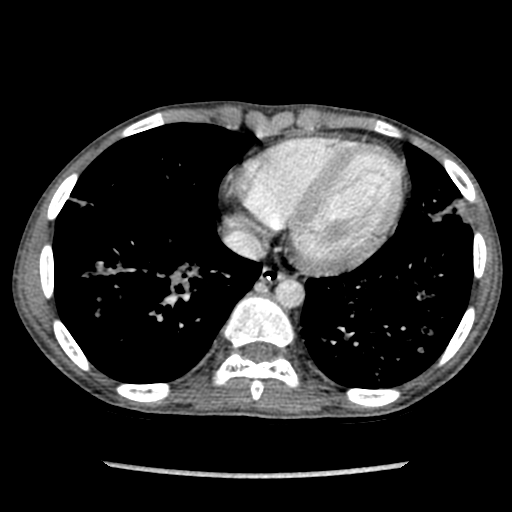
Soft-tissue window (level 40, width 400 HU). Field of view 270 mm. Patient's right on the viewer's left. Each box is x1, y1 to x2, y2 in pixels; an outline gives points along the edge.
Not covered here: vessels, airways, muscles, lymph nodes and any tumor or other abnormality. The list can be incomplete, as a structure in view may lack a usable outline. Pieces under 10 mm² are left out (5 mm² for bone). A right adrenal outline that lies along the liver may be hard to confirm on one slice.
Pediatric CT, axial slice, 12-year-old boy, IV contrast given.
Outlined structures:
Right lung: outline [182, 122, 212, 124, 255, 137, 219, 180, 214, 219, 220, 242, 234, 254, 259, 264, 261, 270, 253, 284, 234, 303, 207, 350, 184, 373, 168, 381, 121, 381, 101, 371, 86, 356, 58, 312, 54, 293, 53, 248, 56, 219, 68, 201, 80, 210, 86, 206, 94, 207, 92, 201, 71, 194, 83, 172, 105, 150, 129, 136] with a hole [112, 246, 120, 253, 124, 264, 137, 267, 138, 271, 119, 274, 115, 278, 91, 276, 87, 280, 79, 276, 85, 269, 92, 269, 97, 259, 112, 266, 117, 260] with a hole [184, 261, 199, 265, 204, 278, 192, 281, 198, 290, 188, 302, 179, 300, 173, 309, 164, 308, 157, 303, 168, 293, 169, 281, 157, 278, 155, 271, 170, 273] with a hole [211, 269, 228, 271, 232, 276, 228, 279, 219, 273, 211, 274] with a hole [98, 305, 102, 306, 104, 315, 95, 318, 93, 311] with a hole [151, 309, 162, 311, 164, 320, 157, 322, 149, 316, 147, 313]
Heart: outline [320, 132, 370, 136, 393, 145, 405, 160, 407, 187, 395, 225, 371, 255, 342, 273, 316, 276, 240, 246, 224, 227, 218, 195, 227, 173, 257, 148, 282, 138]
Vertebral canal: outline [257, 342, 265, 342, 271, 346, 272, 354, 268, 359, 264, 361, 254, 361, 248, 356, 248, 347, 251, 344]
Esophagus: outline [273, 260, 277, 261, 281, 265, 282, 276, 274, 283, 267, 283, 261, 280, 260, 275, 265, 265]
Left lung: outline [409, 146, 430, 156, 457, 189, 458, 194, 444, 207, 436, 211, 420, 211, 432, 224, 449, 215, 456, 216, 471, 229, 473, 272, 469, 297, 447, 344, 420, 373, 389, 387, 349, 387, 329, 377, 308, 350, 308, 338, 303, 335, 304, 326, 300, 322, 306, 299, 306, 282, 311, 278, 348, 274, 393, 236, 412, 197, 412, 177, 406, 161] with a hole [425, 255, 443, 274, 440, 278, 431, 276, 433, 271, 423, 262] with a hole [363, 277, 368, 288, 357, 290, 354, 286] with a hole [411, 287, 424, 288, 437, 297, 419, 302] with a hole [337, 325, 356, 332, 353, 338, 360, 343, 357, 348, 345, 342, 338, 330, 332, 329] with a hole [422, 325, 431, 327, 434, 335, 423, 335, 418, 329] with a hole [328, 333, 338, 340, 334, 346, 319, 338] with a hole [378, 366, 382, 368, 380, 382, 373, 374]
Bone: outline [45, 246, 49, 246, 51, 249, 53, 260, 53, 288, 48, 297, 45, 295, 42, 288, 39, 269, 40, 255]; outline [73, 174, 76, 176, 76, 179, 68, 197, 57, 214, 53, 218, 49, 218, 48, 208, 54, 194, 63, 181]; outline [57, 321, 64, 326, 81, 350, 87, 362, 87, 369, 83, 369, 75, 363, 60, 345, 54, 331, 54, 323]; outline [125, 384, 165, 384, 167, 385, 168, 390, 166, 395, 160, 399, 155, 401, 142, 402, 130, 399, 118, 392, 117, 389]; outline [156, 114, 161, 115, 163, 122, 161, 124, 129, 135, 124, 134, 124, 131, 133, 124]; outline [233, 354, 237, 354, 242, 359, 250, 360, 256, 364, 264, 361, 272, 362, 277, 359, 284, 359, 289, 363, 295, 373, 297, 377, 297, 383, 291, 386, 278, 378, 247, 376, 232, 376, 223, 383, 217, 383, 217, 372, 223, 363]; outline [248, 298, 267, 299, 281, 310, 291, 329, 292, 337, 288, 343, 278, 346, 268, 341, 256, 339, 237, 346, 233, 344, 231, 340, 232, 336, 227, 336, 225, 331, 239, 304]; x1=251 y1=380 x2=263 y2=399; outline [356, 388, 366, 390, 392, 390, 397, 392, 398, 396, 393, 401, 380, 406, 365, 406, 356, 403, 349, 398, 348, 392, 351, 389]; x1=375 y1=121 x2=398 y2=135; outline [469, 309, 473, 310, 474, 318, 468, 334, 455, 353, 446, 361, 441, 363, 440, 362, 442, 357, 451, 339, 465, 313]; outline [446, 160, 449, 160, 457, 165, 471, 182, 475, 195, 472, 200, 465, 197, 451, 178, 445, 166]; outline [476, 234, 479, 234, 482, 237, 486, 247, 486, 260, 483, 272, 479, 277, 476, 276, 474, 271, 474, 239]
Body surface (skin): outline [207, 101, 320, 104, 372, 112, 401, 122, 431, 139, 469, 170, 485, 197, 497, 231, 502, 278, 497, 308, 489, 329, 476, 351, 455, 375, 414, 404, 380, 416, 346, 419, 195, 417, 143, 413, 110, 405, 85, 391, 47, 358, 24, 326, 12, 292, 16, 253, 38, 200, 77, 155, 111, 130, 157, 108]